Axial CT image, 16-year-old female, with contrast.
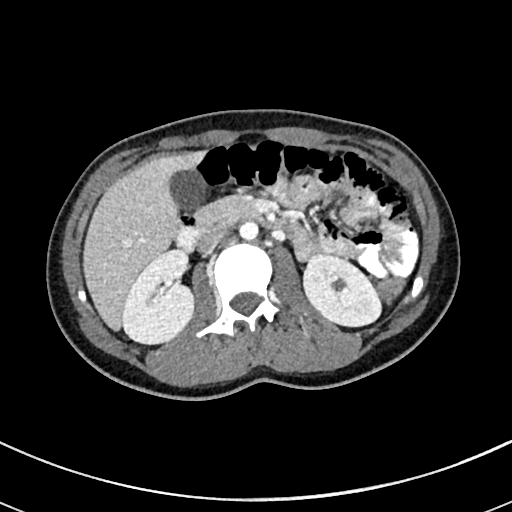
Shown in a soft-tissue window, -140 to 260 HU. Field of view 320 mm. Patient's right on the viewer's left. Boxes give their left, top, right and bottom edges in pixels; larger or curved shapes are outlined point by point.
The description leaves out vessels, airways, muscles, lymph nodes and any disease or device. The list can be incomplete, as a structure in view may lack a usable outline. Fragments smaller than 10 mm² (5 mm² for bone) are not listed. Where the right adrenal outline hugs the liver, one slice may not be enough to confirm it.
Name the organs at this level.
Spinal canal, liver, gallbladder, pancreas, duodenum, small intestine, large intestine, right kidney and left kidney.
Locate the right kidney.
Outline (171, 250) (180, 250) (186, 254) (187, 269) (179, 277) (158, 282) (155, 293) (163, 296) (178, 284) (186, 286) (194, 299) (193, 312) (186, 325) (171, 339) (155, 344) (137, 342) (124, 330) (123, 309) (126, 299) (134, 282) (147, 265).
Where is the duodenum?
Outline (188, 212) (202, 213) (214, 219) (217, 224) (212, 231) (205, 235) (196, 244) (193, 251) (190, 253) (187, 253) (184, 250) (180, 249) (176, 244) (176, 238) (181, 226) (180, 218) (183, 214); outline (259, 216) (261, 216) (266, 221) (272, 223) (286, 220) (293, 224) (299, 224) (305, 231) (305, 237) (302, 241) (292, 241) (288, 238) (286, 232) (283, 229) (268, 229) (262, 227) (255, 222) (254, 219).
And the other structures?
Spinal canal: outline (241, 292) (255, 292) (263, 298) (263, 300) (249, 315) (239, 313) (229, 305) (229, 302) (233, 297)
Liver: outline (202, 150) (205, 153) (194, 167) (179, 169) (168, 179) (169, 193) (179, 213) (179, 228) (166, 250) (154, 257) (132, 282) (123, 302) (120, 327) (115, 331) (100, 315) (84, 274) (84, 248) (96, 207) (107, 190) (130, 172) (160, 158)
Gallbladder: outline (185, 169) (192, 169) (197, 171) (208, 187) (208, 197) (206, 202) (200, 207) (192, 210) (184, 210) (180, 208) (175, 202) (170, 190) (170, 180) (172, 176) (175, 173)
Pancreas: outline (232, 195) (239, 195) (245, 200) (254, 202) (254, 206) (260, 214) (253, 218) (239, 221) (230, 227) (218, 230) (218, 221) (214, 217) (198, 210) (216, 200)
Small intestine: outline (349, 150) (373, 164) (389, 184) (408, 197) (418, 234) (419, 252) (407, 277) (375, 277) (356, 260) (344, 255) (315, 253) (305, 262) (298, 261) (292, 243) (302, 242) (306, 238) (306, 230) (314, 229) (322, 216) (329, 216) (351, 237) (366, 229) (377, 228) (381, 217) (362, 217) (350, 227) (338, 213) (348, 201) (340, 193) (331, 192) (324, 198) (316, 198) (302, 210) (284, 207) (263, 189) (284, 176) (290, 177) (311, 168) (320, 170) (333, 154)
Large intestine: outline (258, 140) (274, 140) (322, 150) (328, 154) (329, 159) (321, 168) (312, 167) (289, 176) (283, 175) (268, 185) (231, 184) (211, 189) (197, 168) (209, 150) (236, 142); outline (389, 277) (403, 277) (406, 280) (403, 290) (394, 302) (390, 305) (386, 304) (381, 300) (377, 291) (378, 282) (383, 278)
Left kidney: outline (317, 254) (341, 258) (365, 275) (381, 305) (380, 314) (374, 321) (362, 326) (344, 326) (331, 321) (315, 308) (304, 291) (303, 276) (308, 261)
Bones: left=79, top=292, right=85, bottom=299; outline (237, 244) (255, 246) (267, 255) (271, 265) (271, 274) (266, 286) (268, 292) (265, 298) (276, 308) (276, 311) (271, 320) (259, 315) (252, 329) (244, 319) (239, 319) (233, 323) (231, 334) (208, 332) (198, 335) (222, 314) (222, 303) (214, 280) (214, 263) (225, 249) with a hole (242, 291) (253, 291) (264, 297) (264, 300) (248, 317) (234, 311) (229, 305) (229, 301); left=412, top=278, right=421, bottom=295
Skin surface: outline (250, 108) (298, 110) (358, 122) (379, 128) (404, 143) (429, 170) (453, 216) (459, 242) (459, 276) (451, 302) (437, 324) (403, 357) (379, 371) (336, 387) (300, 389) (259, 383) (214, 399) (186, 401) (122, 385) (98, 371) (70, 344) (52, 312) (46, 284) (46, 257) (58, 213) (84, 170) (116, 142) (190, 116)